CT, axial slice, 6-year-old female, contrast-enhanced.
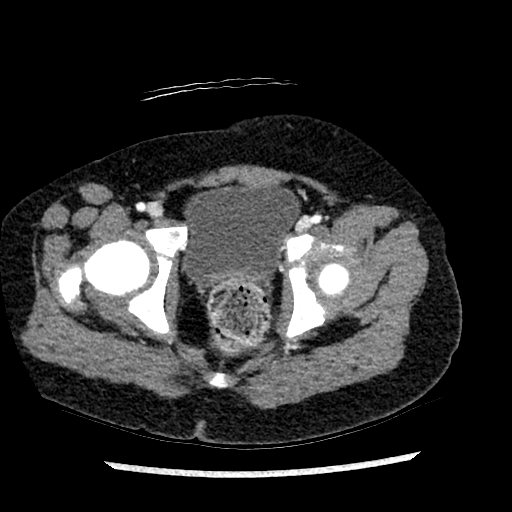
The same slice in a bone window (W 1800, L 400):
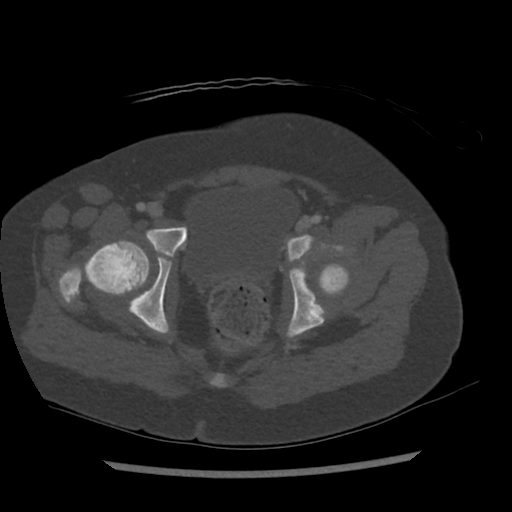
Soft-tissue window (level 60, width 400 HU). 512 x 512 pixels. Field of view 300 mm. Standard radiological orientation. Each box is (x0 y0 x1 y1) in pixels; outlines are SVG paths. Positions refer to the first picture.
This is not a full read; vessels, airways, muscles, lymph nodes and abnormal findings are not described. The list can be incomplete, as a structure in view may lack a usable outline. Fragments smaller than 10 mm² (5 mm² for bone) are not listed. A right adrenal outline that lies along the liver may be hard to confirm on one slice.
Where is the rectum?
Outline M234 277L250 280L264 289L269 302L270 320L267 333L260 344L239 355H226L215 350L210 343L207 303L215 285Z.
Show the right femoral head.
Outline M115 240L133 242L143 250L149 261V272L144 282L133 291L111 294L93 287L84 278L77 298L69 303L66 302L61 297L58 288L60 275L68 268L88 259L103 245Z.
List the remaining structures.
Urinary bladder: outline M269 184L285 187L299 201V212L279 246L274 270L262 273L229 269L196 279L189 277L181 264L190 239L183 215L186 199L195 192L228 185L254 188Z
Uterus and cervix: outline M229 271H241L262 274L265 275L266 278L264 281L260 282L246 276H231L224 278L207 287H200L198 285L199 280L203 278Z
Left femoral head: (317 262 351 295)
Other bones: outline M179 226L186 228L187 237L184 247L178 249L170 258L171 267L163 295V310L168 330L165 333H160L147 326L132 313L129 310V305L133 298L152 286L158 275V253L149 242L146 233L155 228Z; (211 374 224 386); (286 234 312 261); outline M301 264L303 265L306 273L305 282L315 295L316 301L324 310L323 322L290 337L288 336L287 331L294 307V296L289 273L293 268Z; (336 246 342 250)
Skin surface: outline M273 114L319 118L353 133L388 160L435 213L445 234L462 307L459 342L441 378L420 399L391 415L339 433L276 445H220L170 439L99 423L48 399L26 367L1 297L0 240L4 216L24 197L51 180L136 142Z